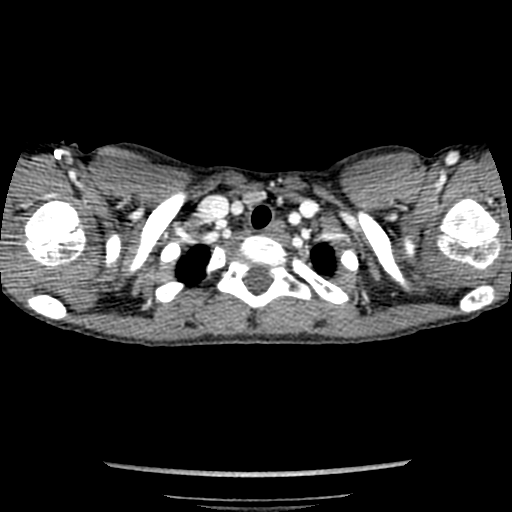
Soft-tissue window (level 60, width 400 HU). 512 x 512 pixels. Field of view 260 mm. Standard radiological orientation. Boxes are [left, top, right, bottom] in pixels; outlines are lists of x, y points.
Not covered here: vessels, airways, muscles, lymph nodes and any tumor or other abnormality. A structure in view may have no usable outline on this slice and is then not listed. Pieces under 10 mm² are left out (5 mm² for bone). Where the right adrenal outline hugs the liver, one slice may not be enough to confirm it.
CT, axial slice, 8 y, male, with intravenous and oral contrast.
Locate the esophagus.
At [268, 221, 283, 233].
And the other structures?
Spinal canal: [244, 268, 270, 291]
Right lung: [177, 246, 207, 285]; 2.2 cm²
Left lung: [312, 244, 333, 273]; 1.2 cm²
Bones: outline 51,201 65,202 76,211 79,221 72,231 75,232 80,227 85,238 83,249 78,258 69,265 62,263 54,266 46,265 34,259 25,245 28,239 25,234 25,227 29,218 40,207; [28, 295, 65, 318]; [106, 235, 120, 264]; outline 174,195 182,196 182,201 177,212 155,241 146,258 138,267 131,268 133,260 137,255 137,250 141,245 141,235 147,219 158,206; [156, 281, 182, 302]; [160, 242, 180, 262]; [208, 246, 225, 269]; outline 232,262 238,262 247,266 248,268 241,280 247,290 256,297 268,290 274,280 272,269 279,266 296,281 307,286 310,297 309,299 303,299 285,295 277,296 263,305 252,306 233,294 223,292 218,287 218,284; [242, 236, 285, 265]; outline 295,259 301,261 304,265 323,279 337,286 346,295 347,299 344,302 335,304 321,297 311,284 294,270 292,262; [341, 250, 358, 270]; outline 363,214 372,219 387,236 390,243 391,254 394,263 401,275 401,279 394,277 381,264 361,227 359,220 360,216; outline 464,199 471,199 480,205 498,224 495,236 499,240 500,248 497,256 484,268 451,258 438,245 440,237 447,234 440,227 443,220 454,205; [461, 286, 493, 311]
Skin surface: outline 38,142 62,142 82,148 134,143 190,163 259,171 321,168 361,150 384,145 433,152 457,144 475,144 489,154 510,209 510,297 467,321 393,339 354,344 157,347 108,341 61,329 29,315 1,292 1,209 23,152